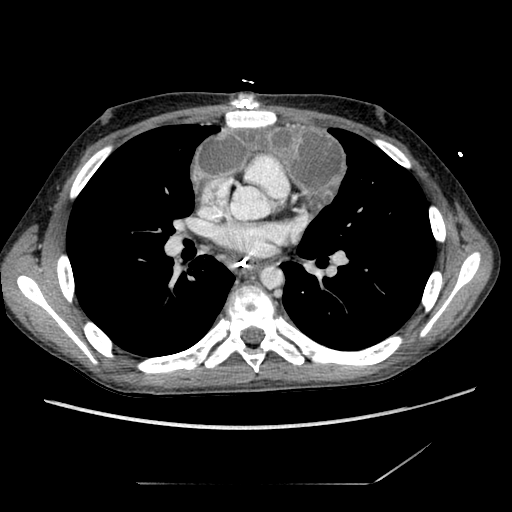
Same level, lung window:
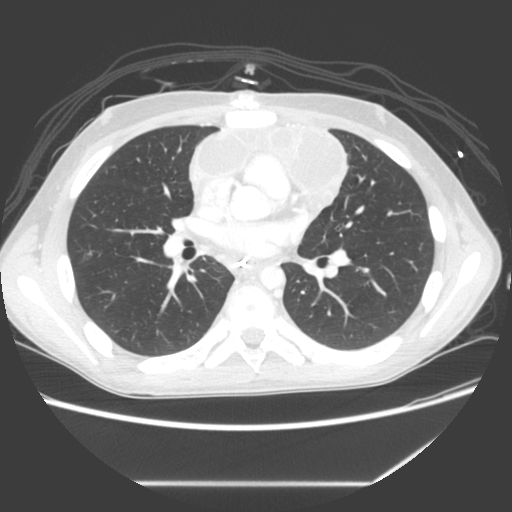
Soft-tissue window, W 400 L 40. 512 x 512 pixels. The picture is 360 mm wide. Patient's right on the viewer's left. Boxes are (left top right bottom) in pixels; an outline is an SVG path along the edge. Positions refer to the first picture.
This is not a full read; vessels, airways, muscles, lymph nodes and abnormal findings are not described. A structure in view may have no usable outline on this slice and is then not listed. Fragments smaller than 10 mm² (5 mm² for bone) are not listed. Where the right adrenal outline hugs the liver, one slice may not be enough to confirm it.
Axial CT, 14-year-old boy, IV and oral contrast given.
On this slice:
[{"structure": "right lung", "location": ["outline M186 124L213 126L216 130L204 137L193 150L189 162L193 208L188 215L172 219L173 232L163 244V253L172 260V264L167 283L169 292L161 307L166 305L171 295L176 296L174 287L183 274L189 282L196 280L189 273L192 260L182 256L186 242H191L195 249L193 260L199 256H210L222 264L234 279L209 328L192 345L164 355H140L116 343L82 308L66 248L68 222L80 193L121 146L156 128Z with a hole M159 227L161 234L129 232L131 229Z"]},
{"structure": "thymus", "location": ["outline M288 125L325 130L343 151V175L333 196L324 205L311 209L283 161L274 151L267 149H256L233 173L193 183L191 167L195 152L209 137L227 130H261Z"]},
{"structure": "heart", "location": ["outline M263 151L280 160L309 216L298 240L285 248L280 256L270 259L212 243L204 239L196 227V208L204 184L239 174L257 153Z"]},
{"structure": "esophagus", "location": ["(227 253 260 276)"]},
{"structure": "spinal canal", "location": ["(242 327 263 343)"]},
{"structure": "left lung", "location": ["outline M332 129L360 136L413 177L427 205V219L435 245L431 270L411 314L386 337L358 349H336L313 339L294 322L282 301L286 275L281 266L285 262H294L314 276L319 290L331 294L348 314L346 305L323 281L333 278L340 266L350 263L346 252L340 247L336 249L327 256L325 266L317 265V257L309 259L298 253V245L306 229L337 196L348 171V155L339 139L331 133Z with a hole M374 281L386 293L385 295L375 288L372 283Z"]},
{"structure": "bones", "location": ["outline M23 275L32 279L36 283L47 304L66 323L83 343L95 360V363L87 356L46 310L24 295L17 283V279Z", "(57 256 73 301)", "outline M105 148H109V151L104 159L78 193L71 196L70 193L73 183L80 170L95 154Z with a hole M98 158L101 159L93 169L84 177L83 176L87 169Z", "outline M88 323H92L95 325L111 342L110 357L99 352L89 342L84 331V327Z", "outline M244 290L258 295L263 293L271 303L274 320L281 318L313 342L331 350L358 352L392 337L401 341L392 353L374 364L356 366L313 362L305 355L302 363L294 364L272 349L264 351L260 344L265 332L250 325L240 331L239 337L245 346L244 352L263 354L256 372L237 350L213 367H206L202 361L192 369L168 372L149 373L139 368L148 359L187 350L222 319L230 322V310H235V299Z with a hole M228 328L229 337L206 360L210 347L225 335Z with a hole M276 328L302 351L297 352L278 336Z", "(226 108 275 127)", "outline M377 140L390 144L399 150L409 162V166L406 167L392 158L378 145L376 142Z", "outline M474 253H477L479 255V263L475 273L470 280L465 283L454 294L429 330L424 335H421L422 330L444 304L455 287L463 263L469 256Z", "(422 272 442 310)", "(429 208 445 240)"]},
{"structure": "skin surface", "location": ["outline M240 90L262 94L343 96L374 104L397 118L448 168L492 235L499 251V271L495 282L457 334L408 371L382 383L246 395L159 396L117 393L106 389L44 350L14 324L1 296V245L66 150L108 109L158 94Z"]}]